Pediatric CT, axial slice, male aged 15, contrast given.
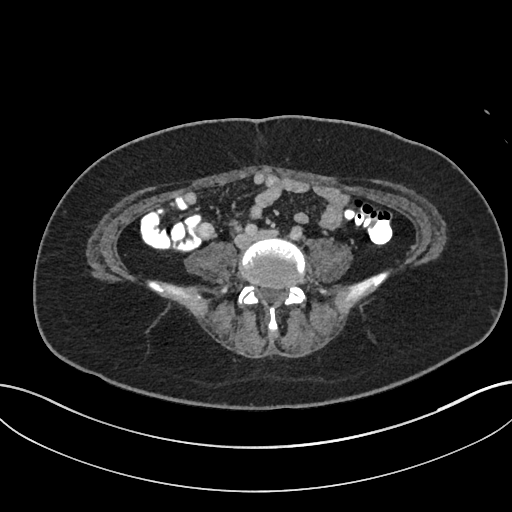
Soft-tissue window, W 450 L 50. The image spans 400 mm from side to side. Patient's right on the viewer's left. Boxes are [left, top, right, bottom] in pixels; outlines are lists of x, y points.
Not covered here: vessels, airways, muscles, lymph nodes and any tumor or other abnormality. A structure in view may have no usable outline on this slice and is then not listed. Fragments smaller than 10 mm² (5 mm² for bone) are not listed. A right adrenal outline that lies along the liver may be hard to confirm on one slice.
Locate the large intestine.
Outline 356,197 365,200 379,209 387,209 391,213 389,224 392,235 386,242 381,244 373,242 370,239 368,231 365,227 357,225 352,218 348,220 345,218 345,209.
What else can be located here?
- Small intestine: [140, 207, 214, 252]; [169, 191, 196, 210]; outline 257,171 274,174 281,179 292,179 313,185 336,188 348,194 350,200 342,211 340,223 333,229 326,229 319,225 318,222 328,205 328,200 324,196 314,192 312,188 303,192 292,192 283,189 278,198 270,206 264,207 261,210 261,216 259,218 251,219 249,217 249,210 255,203 254,199 256,194 267,188 264,182 254,183 254,174; [294, 212, 308, 223]
- Skeleton: [151, 283, 161, 290]; [239, 286, 257, 303]; outline 273,238 289,242 300,251 304,260 304,266 301,272 298,270 296,262 293,259 282,257 276,253 271,252 257,254 246,264 242,262 244,254 253,244 261,240; [269, 309, 276, 329]; [286, 287, 304, 303]; outline 381,274 384,277 380,282 375,285 372,283 360,293 352,294 352,291 356,286
- Outer skin contour: outline 286,115 331,118 375,126 436,150 465,174 495,218 509,270 505,301 489,334 471,350 412,381 360,399 303,409 240,411 174,403 122,389 60,360 38,329 33,299 34,269 48,221 74,181 115,148 159,130 202,120